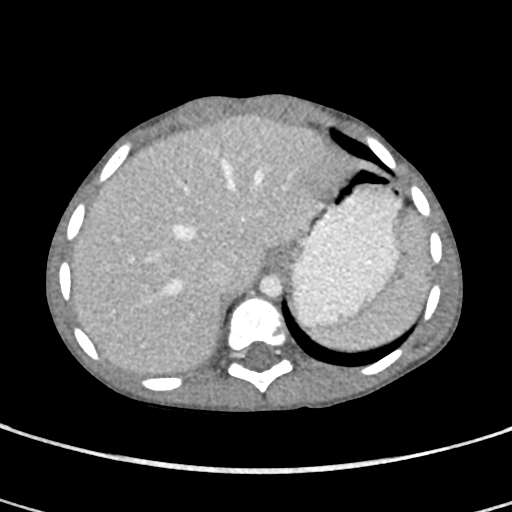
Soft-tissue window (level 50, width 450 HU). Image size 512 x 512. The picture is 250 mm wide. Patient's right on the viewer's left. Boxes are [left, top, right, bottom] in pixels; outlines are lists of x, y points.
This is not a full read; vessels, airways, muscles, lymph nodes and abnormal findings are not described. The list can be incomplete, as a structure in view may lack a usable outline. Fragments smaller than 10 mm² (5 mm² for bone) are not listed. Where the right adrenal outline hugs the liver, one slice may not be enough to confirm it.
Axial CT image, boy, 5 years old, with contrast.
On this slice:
[{"structure": "liver", "location": ["outline 242,114 315,128 353,155 357,163 296,236 265,249 250,284 224,298 213,350 201,365 175,375 145,375 121,369 95,346 81,326 72,304 71,258 90,204 117,170 152,142 192,126"]},
{"structure": "spinal canal", "location": ["outline 255,342 262,342 270,349 273,354 273,361 266,369 255,370 249,367 245,361 245,357 248,350"]},
{"structure": "esophagus", "location": ["outline 280,247 291,248 288,260 288,268 284,272 274,270 270,267 267,261 268,253 271,250"]},
{"structure": "left lung", "location": ["outline 285,309 299,329 311,341 333,352 339,352 342,354 358,354 382,348 397,340 399,343 388,353 369,363 364,363 361,365 340,365 338,363 330,363 328,361 314,357 302,348 294,338 286,323", "outline 333,133 342,134 362,144 376,156 379,163 378,164 369,159 355,155 345,149 333,137"]},
{"structure": "stomach", "location": ["outline 361,159 380,168 403,190 404,203 393,223 400,250 399,264 387,285 355,317 329,327 304,327 294,315 289,295 292,250 310,219 323,208"]},
{"structure": "spleen", "location": ["outline 408,206 419,214 430,230 431,276 416,319 396,337 364,349 332,347 313,338 308,332 312,328 332,328 361,315 391,282 402,257 395,221"]},
{"structure": "bones", "location": ["[59, 262, 70, 299]", "[67, 204, 84, 239]", "[75, 328, 97, 359]", "outline 126,144 129,146 129,149 123,161 108,177 101,181 100,176 105,165 118,149", "outline 172,377 178,378 181,382 177,387 170,390 153,390 146,387 143,384 145,380 152,378", "outline 283,360 287,360 292,368 288,372 283,373 273,379 264,391 260,391 257,387 247,380 231,375 228,371 231,365 236,363 246,369 261,373 270,369", "outline 253,298 264,300 274,307 279,314 278,319 280,324 272,334 275,336 282,333 284,339 281,343 274,345 262,340 254,340 241,349 234,349 229,343 233,314 242,303", "[362, 350, 401, 374]", "[367, 138, 395, 168]", "[411, 186, 429, 215]", "[425, 286, 439, 319]", "[430, 233, 441, 262]"]},
{"structure": "skin surface", "location": ["outline 260,94 287,94 356,118 374,130 425,179 443,209 461,264 463,293 455,328 448,341 418,367 376,391 330,407 219,411 163,405 121,395 80,364 62,340 52,318 46,297 46,264 58,223 88,173 106,151 135,126 198,98 253,97"]}]